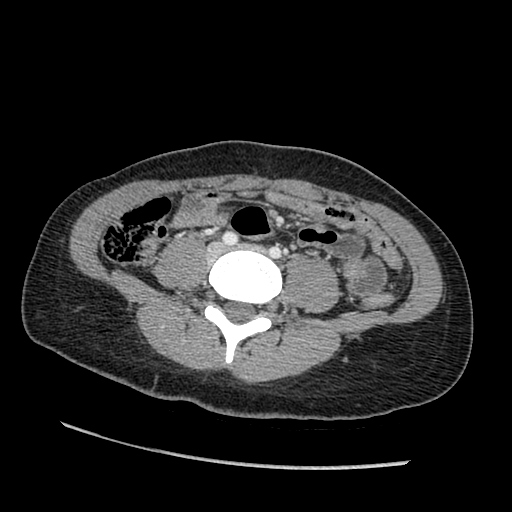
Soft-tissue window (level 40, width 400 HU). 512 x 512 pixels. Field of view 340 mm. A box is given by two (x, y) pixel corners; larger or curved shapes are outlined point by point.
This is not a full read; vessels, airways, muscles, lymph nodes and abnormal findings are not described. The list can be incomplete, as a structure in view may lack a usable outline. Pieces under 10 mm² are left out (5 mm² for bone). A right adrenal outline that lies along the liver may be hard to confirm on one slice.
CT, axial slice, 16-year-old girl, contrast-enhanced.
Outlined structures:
Large intestine: outline (158, 196) (168, 196) (171, 199) (173, 210) (165, 218) (168, 235) (160, 243) (154, 258) (143, 266) (120, 265) (110, 261) (102, 253) (100, 247) (100, 240) (106, 228) (126, 209); outline (265, 189) (313, 202) (338, 204) (365, 212) (376, 221) (393, 243) (401, 255) (402, 267) (397, 270) (392, 269) (381, 256) (372, 250) (368, 238) (359, 234) (354, 228) (343, 230) (335, 224) (317, 221) (297, 211) (272, 203) (264, 197) (263, 191); (359, 293)-(393, 310)
Small intestine: outline (192, 189) (230, 192) (230, 195) (218, 204) (217, 207) (220, 211) (228, 211) (248, 204) (263, 206) (269, 214) (274, 232) (265, 237) (251, 239) (222, 225) (171, 227) (181, 197); outline (311, 224) (325, 224) (340, 234) (353, 234) (362, 238) (366, 246) (361, 257) (365, 258) (373, 254) (383, 263) (386, 272) (385, 286) (380, 291) (351, 295) (344, 282) (342, 262) (336, 256) (321, 249) (297, 244) (296, 230)
Bones: outline (209, 305) (217, 308) (231, 323) (235, 325) (247, 323) (257, 317) (265, 317) (271, 322) (271, 324) (266, 330) (256, 332) (241, 339) (236, 344) (232, 360) (228, 363) (225, 360) (226, 339) (219, 327) (209, 320) (204, 313) (205, 309); outline (238, 250) (259, 253) (268, 258) (279, 269) (281, 289) (277, 295) (265, 302) (253, 303) (230, 299) (216, 291) (209, 282) (212, 266) (223, 255)
Skin surface: outline (225, 140) (299, 146) (350, 160) (395, 188) (445, 234) (463, 266) (473, 313) (473, 336) (467, 363) (457, 381) (445, 393) (422, 405) (367, 419) (242, 419) (219, 415) (192, 403) (150, 397) (69, 361) (29, 336) (21, 315) (24, 279) (40, 234) (60, 203) (84, 184) (146, 158)